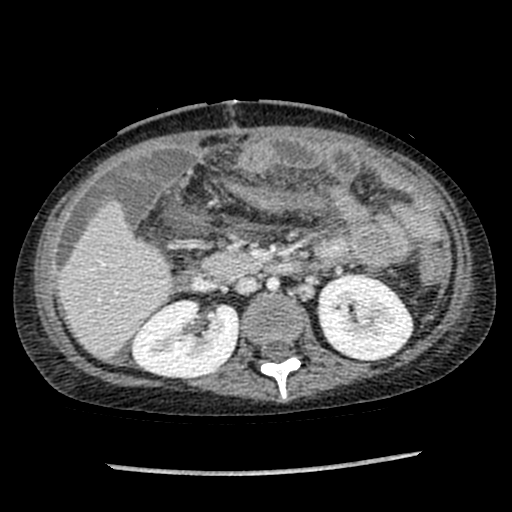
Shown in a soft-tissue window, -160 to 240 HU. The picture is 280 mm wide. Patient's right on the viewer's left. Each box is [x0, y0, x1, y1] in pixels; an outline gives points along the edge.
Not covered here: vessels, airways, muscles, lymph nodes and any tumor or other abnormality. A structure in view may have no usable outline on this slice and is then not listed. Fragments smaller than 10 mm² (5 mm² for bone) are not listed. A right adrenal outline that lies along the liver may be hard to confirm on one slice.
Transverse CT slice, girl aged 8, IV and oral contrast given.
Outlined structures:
- Liver: outline 112,200 119,200 131,231 165,257 172,272 173,286 170,295 140,323 118,356 103,360 90,353 72,332 60,301 57,278 95,212; area 34.3 cm²
- Right kidney: outline 183,300 196,302 204,313 220,305 228,305 234,310 237,336 231,354 221,366 204,375 174,377 144,369 132,355 134,338 156,312; area 19.1 cm²
- Duodenum: [188, 271, 218, 292]; [262, 261, 317, 277]; area 3.7 cm²
- Pancreas: [201, 250, 260, 284]; area 4.0 cm²
- Left kidney: outline 354,274 368,276 387,286 403,303 412,321 411,332 404,343 382,359 365,360 342,353 329,342 320,321 319,296 324,287 338,278; area 18.5 cm²
- Bone: outline 292,357 296,358 300,362 300,364 296,369 291,370 287,373 285,378 286,396 284,398 282,397 278,381 272,375 264,373 261,370 261,366 265,363 279,364
- Body surface (skin): outline 228,100 287,100 337,110 403,140 431,159 457,184 485,231 495,274 495,310 491,326 481,344 465,361 441,379 392,398 262,417 183,417 116,410 74,400 48,383 20,341 13,305 16,263 26,233 41,205 75,164 126,126 174,108